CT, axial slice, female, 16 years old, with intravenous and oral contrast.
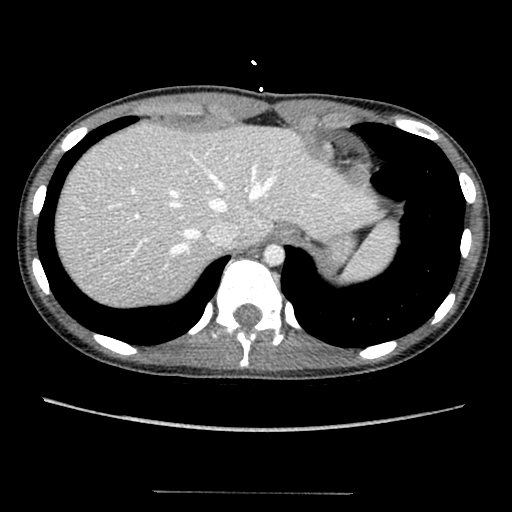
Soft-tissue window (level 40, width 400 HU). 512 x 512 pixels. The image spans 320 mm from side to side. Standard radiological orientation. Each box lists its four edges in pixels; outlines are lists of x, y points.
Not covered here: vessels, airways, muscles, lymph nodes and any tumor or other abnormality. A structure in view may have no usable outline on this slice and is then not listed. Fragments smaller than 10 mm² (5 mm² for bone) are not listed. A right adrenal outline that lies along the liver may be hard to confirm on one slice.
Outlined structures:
Right lung at outline (127, 117) (133, 120) (93, 142) (67, 170) (53, 211) (53, 247) (71, 283) (92, 302) (113, 310) (165, 308) (177, 304) (196, 287) (212, 263) (226, 258) (217, 286) (199, 318) (186, 331) (158, 343) (131, 343) (83, 325) (56, 298) (38, 251) (40, 213) (60, 161) (93, 130); 31.0 cm². Liver at outline (142, 123) (183, 130) (235, 125) (290, 130) (325, 169) (371, 197) (381, 209) (381, 216) (371, 223) (327, 238) (316, 237) (290, 221) (276, 221) (261, 241) (214, 253) (186, 290) (169, 301) (135, 306) (103, 303) (84, 292) (64, 267) (55, 236) (56, 211) (66, 180) (79, 159) (102, 139); 149.3 cm². Spinal canal: left=234, top=303, right=261, bottom=326. Esophagus at left=274, top=224, right=292, bottom=240; 1.1 cm². The left lung is at outline (357, 124) (382, 124) (432, 142) (451, 165) (465, 204) (457, 268) (449, 290) (435, 310) (422, 323) (398, 337) (348, 347) (329, 343) (300, 324) (294, 305) (282, 290) (282, 271) (286, 248) (299, 249) (309, 257) (315, 275) (326, 288) (343, 292) (383, 276) (404, 246) (402, 219) (408, 199) (386, 193) (374, 182) (375, 175) (388, 160) (378, 155) (354, 128); 74.0 cm². Heart: left=314, top=131, right=370, bottom=181; 8.0 cm². The stomach is at left=323, top=234, right=358, bottom=270; 3.3 cm². The spleen is at outline (387, 219) (394, 219) (397, 222) (398, 229) (394, 248) (385, 265) (378, 272) (368, 277) (355, 281) (344, 280) (342, 273) (346, 266) (370, 235) (374, 227); 7.5 cm². The bones are at left=32, top=185, right=45, bottom=214; outline (34, 259) (39, 261) (47, 280) (47, 293) (40, 287) (33, 273) (32, 262); outline (81, 127) (84, 127) (86, 129) (85, 134) (70, 148) (64, 150) (61, 145) (66, 136) (72, 131); outline (95, 335) (102, 335) (123, 342) (132, 347) (135, 350) (135, 352) (131, 354) (120, 354) (115, 352) (99, 343) (95, 339); outline (209, 303) (211, 304) (212, 308) (209, 320) (201, 329) (191, 334) (189, 332) (190, 330) (201, 319); outline (240, 260) (250, 260) (264, 266) (270, 273) (281, 297) (280, 326) (277, 332) (282, 338) (277, 344) (273, 343) (276, 336) (276, 331) (273, 328) (256, 329) (255, 326) (261, 319) (262, 312) (252, 303) (242, 303) (235, 308) (232, 315) (238, 326) (230, 332) (226, 326) (216, 320) (219, 313) (217, 295) (225, 271) (231, 263); outline (240, 332) (243, 333) (247, 340) (250, 339) (250, 336) (252, 334) (254, 334) (255, 336) (253, 339) (249, 341) (250, 345) (247, 354) (246, 365) (240, 364) (244, 355) (243, 346) (237, 338) (237, 335); left=285, top=302, right=298, bottom=327; outline (392, 341) (396, 344) (394, 348) (386, 354) (376, 358) (364, 358) (360, 355) (362, 351) (371, 346); outline (398, 120) (411, 120) (424, 124) (430, 127) (437, 134) (438, 137) (436, 139) (431, 139) (407, 131) (397, 125); outline (450, 294) (453, 294) (454, 296) (452, 306) (441, 319) (433, 323) (432, 322) (435, 317) (436, 311); left=459, top=173, right=475, bottom=202; left=460, top=229, right=471, bottom=257. Skin surface at outline (187, 85) (219, 85) (378, 100) (411, 110) (448, 134) (479, 174) (487, 197) (490, 222) (487, 256) (479, 283) (453, 326) (430, 347) (399, 365) (362, 375) (319, 380) (213, 380) (148, 375) (113, 369) (70, 346) (40, 315) (26, 291) (20, 272) (16, 235) (20, 201) (28, 176) (55, 139) (88, 112) (137, 92).